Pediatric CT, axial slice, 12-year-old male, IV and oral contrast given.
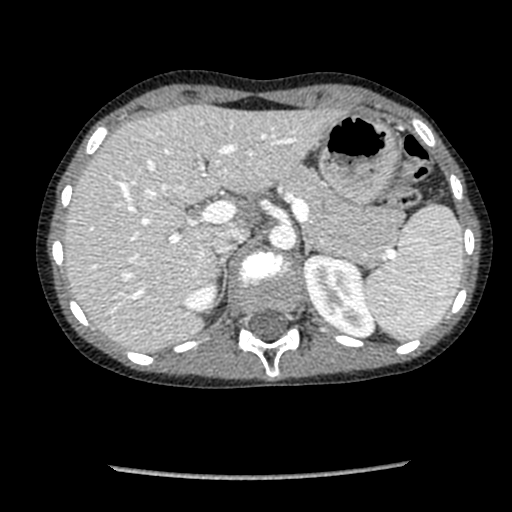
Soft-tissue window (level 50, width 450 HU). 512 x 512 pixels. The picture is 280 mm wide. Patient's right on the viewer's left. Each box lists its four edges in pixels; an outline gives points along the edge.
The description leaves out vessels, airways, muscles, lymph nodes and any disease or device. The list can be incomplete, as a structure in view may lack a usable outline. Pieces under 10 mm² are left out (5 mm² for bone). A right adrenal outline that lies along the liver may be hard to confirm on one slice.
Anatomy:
| Label | Position |
|---|---|
| Liver | outline (194, 104) (239, 111) (289, 111) (316, 107) (345, 111) (326, 125) (295, 165) (265, 189) (242, 194) (221, 187) (185, 210) (193, 220) (211, 226) (242, 219) (249, 233) (241, 244) (216, 259) (214, 275) (209, 280) (179, 300) (183, 309) (202, 318) (203, 327) (164, 349) (137, 351) (101, 330) (72, 291) (64, 257) (70, 203) (90, 162) (116, 130) (165, 110) |
| Right kidney | left=182, top=282, right=217, bottom=311 |
| Right adrenal | left=215, top=256, right=226, bottom=304 |
| Vertebral canal | left=250, top=310, right=287, bottom=338 |
| Pancreas | outline (298, 168) (315, 173) (334, 195) (349, 204) (390, 208) (403, 213) (404, 218) (395, 240) (386, 247) (384, 258) (376, 266) (369, 269) (344, 257) (320, 253) (306, 242) (302, 228) (309, 219) (308, 205) (279, 185) (287, 174) |
| Left kidney | outline (317, 255) (349, 261) (358, 269) (362, 279) (364, 300) (375, 322) (375, 329) (370, 335) (357, 337) (338, 330) (314, 306) (306, 285) (304, 263) |
| Left adrenal | left=305, top=244, right=311, bottom=256 |
| Stomach | outline (345, 115) (377, 119) (388, 125) (398, 138) (401, 157) (397, 178) (390, 190) (377, 199) (354, 202) (339, 196) (328, 186) (320, 170) (317, 154) (320, 139) (336, 119) |
| Spleen | outline (432, 204) (448, 208) (459, 225) (462, 240) (459, 283) (447, 312) (433, 328) (417, 338) (401, 340) (379, 325) (368, 305) (364, 285) (371, 273) (396, 257) (400, 232) (410, 216) |
| Large bowel | outline (405, 132) (413, 134) (426, 147) (433, 160) (432, 168) (424, 179) (412, 184) (412, 186) (420, 192) (421, 196) (418, 202) (406, 209) (400, 209) (395, 206) (380, 206) (378, 201) (394, 189) (399, 179) (405, 161) (405, 155) (401, 145) (402, 136) |
| Bone | left=52, top=241, right=63, bottom=264; left=61, top=185, right=72, bottom=206; left=70, top=301, right=88, bottom=325; left=86, top=127, right=106, bottom=153; left=127, top=352, right=152, bottom=365; left=174, top=341, right=197, bottom=352; outline (243, 329) (250, 332) (254, 337) (266, 344) (271, 344) (277, 341) (286, 335) (290, 330) (295, 329) (298, 333) (298, 345) (294, 349) (285, 350) (280, 355) (277, 363) (278, 374) (270, 376) (266, 373) (266, 369) (257, 354) (249, 350) (245, 351) (240, 347) (239, 338) (240, 332); left=240, top=251, right=288, bottom=285; left=335, top=335, right=362, bottom=346; left=396, top=339, right=419, bottom=353; left=413, top=119, right=434, bottom=146; left=450, top=175, right=462, bottom=199; left=452, top=290, right=466, bottom=312; left=464, top=229, right=474, bottom=253 |
| Body surface (skin) | outline (174, 70) (207, 70) (258, 79) (311, 72) (341, 72) (381, 84) (422, 108) (467, 166) (491, 227) (492, 251) (487, 280) (477, 308) (461, 334) (435, 358) (410, 371) (327, 385) (231, 389) (175, 387) (120, 375) (84, 356) (59, 326) (41, 286) (36, 263) (36, 234) (44, 196) (58, 164) (77, 134) (106, 103) (142, 80) |